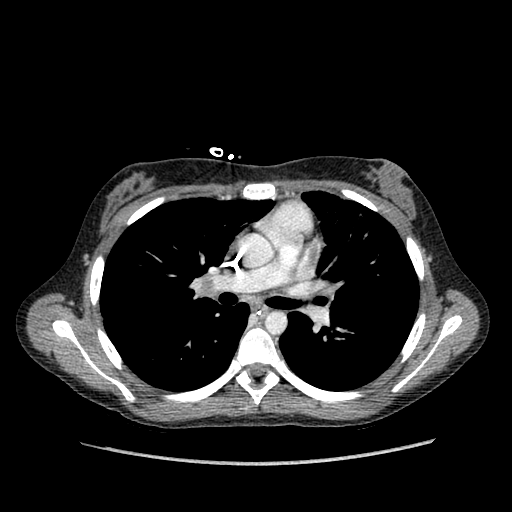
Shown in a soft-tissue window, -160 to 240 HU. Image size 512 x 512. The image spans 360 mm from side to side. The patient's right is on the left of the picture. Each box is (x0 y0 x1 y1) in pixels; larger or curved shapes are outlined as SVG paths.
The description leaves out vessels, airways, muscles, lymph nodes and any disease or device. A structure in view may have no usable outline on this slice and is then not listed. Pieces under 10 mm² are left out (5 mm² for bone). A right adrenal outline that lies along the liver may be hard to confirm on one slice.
CT, axial slice, girl aged 13, IV and oral contrast given.
Structures:
- Spinal canal: outline M254 363H261L264 364L266 367L265 375L259 379L252 378L248 372L249 367Z
- Right lung: outline M190 198L270 200L272 206L260 218L246 222L229 244L222 261L211 265L188 286L194 299L216 301L221 294L229 292L249 307L247 323L228 366L218 377L200 387L172 391L146 382L123 360L104 327L100 290L108 255L124 231L155 208Z with a hole M201 253L205 257L203 265L199 263Z
- Left lung: outline M275 296L289 298L298 302V304L295 307L288 309L273 307L270 304V300Z; outline M305 192H325L378 214L396 232L417 278V310L397 355L376 377L351 389H324L309 383L293 371L280 348V338L288 327L291 312L304 314L311 321L313 334L325 327L331 333L340 334L334 336V340L342 341L345 334L354 333L347 327L335 325L330 319L336 292L346 281L324 276L337 261V255L324 268H318L327 244L322 221L302 197Z; (315 297 325 304)
- Heart: outline M286 200L306 204L319 222L321 250L315 268L305 282L289 291L266 296L243 293L226 276L223 265L226 251L243 229Z
- Esophagus: (253 305 268 318)
- Right breast: outline M188 158L203 160L210 164L212 168L210 174L199 181L166 185L141 195L123 205L111 217L99 238L90 241L84 237L82 226L92 201L121 169L136 163Z
- Left breast: outline M315 156L384 158L397 164L427 200L433 217V227L426 233L422 232L399 207L382 195L350 181L318 171L312 165V159Z
- Skeleton: outline M56 320L66 321L70 325L78 343L87 354L92 363L102 373L123 384L132 395V400L126 399L121 390L114 383L99 374L86 361L80 349L69 338L61 337L54 331L52 324Z; outline M98 258H100L103 262V271L99 285L98 296L95 302L93 303L89 296V284L91 270L95 261Z; outline M99 330L105 334L119 355L120 366L118 368L110 361L103 350L98 337Z; outline M157 198L162 199V201L158 205L150 209L134 221L130 223L128 222L129 218L135 211Z; outline M254 328H260L268 334L279 360L283 362L292 374L302 381L320 390L354 393L357 395L350 399L334 402L319 400L294 386L270 363L255 361L241 365L222 386L204 398L196 401H181L171 397L197 390L220 378L229 369L232 362L237 360L241 341Z; outline M243 371L248 375L250 379L248 385L254 390H259L266 384L264 380L270 372L274 373L278 377V380L262 396L259 403L256 404L249 392L236 379V377Z; outline M266 183L271 184L274 187V193L269 197L259 199L250 198L246 197L243 193L244 188L250 184Z; outline M344 190L353 191L359 194L370 201L375 206L376 209H371L362 203L347 197L343 193Z; outline M455 315H458L461 318L462 320L460 324L451 333L440 340L433 352L415 374L400 388L396 391H393L394 387L414 371L428 356V354L438 340L444 323L446 320Z; outline M421 315H423L425 318L422 333L412 352L407 358L403 360L404 345L408 339L412 328Z; outline M409 238L415 243L420 251L424 265V274L422 277L418 275L408 253L407 241Z
- Outer skin contour: outline M204 156L225 157L261 166L315 156L384 157L399 166L426 198L452 256L486 303L489 325L480 347L444 382L410 405L377 421L345 427L282 425L163 429L129 420L78 394L39 365L22 346L16 330L21 304L63 264L90 204L118 171L140 162Z